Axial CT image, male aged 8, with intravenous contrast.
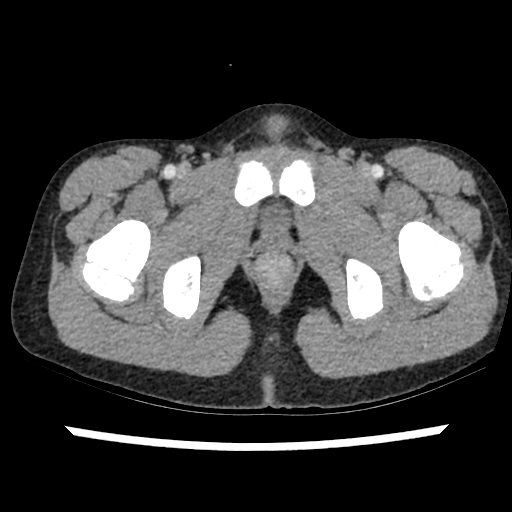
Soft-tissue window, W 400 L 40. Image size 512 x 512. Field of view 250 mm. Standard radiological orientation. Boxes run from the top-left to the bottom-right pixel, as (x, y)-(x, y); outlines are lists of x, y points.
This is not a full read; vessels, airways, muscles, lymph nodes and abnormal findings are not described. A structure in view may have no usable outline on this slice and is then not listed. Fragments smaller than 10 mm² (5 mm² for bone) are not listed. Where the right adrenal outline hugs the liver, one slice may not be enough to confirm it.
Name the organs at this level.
Upper right femur, rectum, bladder, prostate gland and upper left femur.
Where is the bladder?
At (259, 203)-(291, 233).
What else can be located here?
- Upper right femur: outline (127, 219) (137, 219) (147, 225) (150, 231) (150, 250) (137, 277) (135, 292) (127, 301) (117, 302) (95, 293) (84, 281) (82, 267) (90, 244) (113, 226)
- Rectum: (255, 252)-(292, 291)
- Prostate gland: (263, 235)-(287, 251)
- Upper left femur: outline (413, 220) (430, 225) (438, 233) (454, 241) (460, 248) (463, 272) (457, 286) (431, 302) (421, 302) (414, 298) (410, 291) (410, 282) (399, 259) (398, 234) (403, 225)
- Remaining bones: (163, 256)-(200, 318); (234, 161)-(272, 206); (279, 160)-(314, 205); (346, 259)-(382, 318)
- Body surface (skin): outline (263, 104) (290, 104) (305, 108) (357, 136) (415, 138) (447, 144) (465, 152) (486, 169) (510, 211) (511, 240) (510, 301) (490, 350) (471, 366) (445, 379) (381, 401) (326, 409) (225, 410) (171, 403) (101, 383) (41, 359) (25, 349) (12, 325) (12, 295) (36, 210) (57, 170) (74, 154) (95, 144) (129, 138) (191, 137) (238, 112)